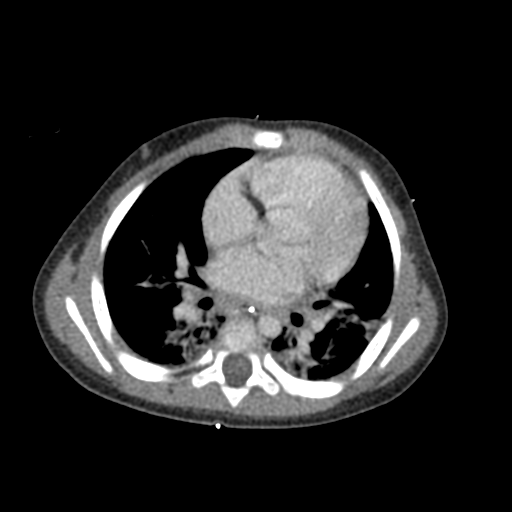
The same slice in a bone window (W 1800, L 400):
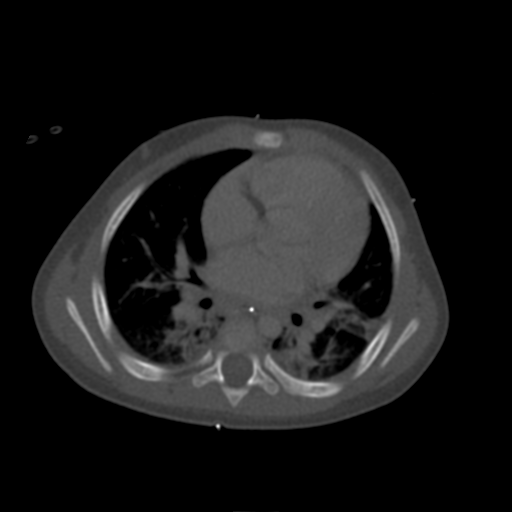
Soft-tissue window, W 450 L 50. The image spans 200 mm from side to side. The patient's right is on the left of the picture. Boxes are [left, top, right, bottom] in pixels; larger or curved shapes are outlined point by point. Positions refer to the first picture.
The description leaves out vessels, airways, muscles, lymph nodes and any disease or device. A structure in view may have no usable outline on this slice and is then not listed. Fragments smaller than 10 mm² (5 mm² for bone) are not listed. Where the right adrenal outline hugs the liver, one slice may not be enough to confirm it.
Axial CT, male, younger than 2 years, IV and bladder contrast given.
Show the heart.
Outline 276,150 315,151 329,156 357,182 368,206 367,234 347,271 321,291 277,308 245,295 211,288 202,278 202,270 209,257 202,229 206,198 230,171 254,156.
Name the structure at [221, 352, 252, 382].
Spinal canal.
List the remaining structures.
- Right lung: outline 230,148 248,150 251,154 225,173 203,200 199,220 205,245 204,260 192,262 182,241 177,243 172,275 179,300 171,308 173,326 164,332 163,339 163,345 177,353 172,359 155,361 136,351 112,319 104,284 108,247 130,209 155,180 190,158
- Esophagus: [225, 296, 262, 317]
- Left lung: [272, 337, 286, 350]; outline 370,206 383,224 391,252 393,286 389,303 378,319 363,325 367,343 353,362 330,377 315,377 310,372 317,364 311,351 316,335 331,322 345,326 359,320 353,307 332,293 355,264 364,245
- Skeleton: outline 67,297 69,297 76,305 83,323 87,328 100,353 110,365 111,371 108,372 102,366 85,336 68,313 66,308; outline 94,277 97,279 103,290 109,318 111,321 111,342 109,342 102,333 93,310 91,298 91,285; outline 141,184 143,185 141,191 118,223 113,233 108,239 105,247 102,250 102,235 112,213 121,201 131,191; outline 121,352 168,370 168,372 165,375 166,379 161,381 146,381 138,379 130,374 120,363 118,355; outline 221,351 227,352 222,360 221,365 221,370 224,376 224,386 236,389 244,388 246,386 246,382 252,374 252,360 249,355 255,354 259,359 261,369 277,384 279,388 277,392 272,395 260,385 252,385 248,389 247,393 234,406 223,392 222,385 217,381 209,381 199,387 196,387 192,383 192,378 211,366 214,363 217,354; [200, 351, 211, 363]; [254, 132, 281, 147]; outline 268,353 285,372 295,378 308,381 338,382 342,385 342,388 334,395 323,398 310,398 297,394 292,394 285,390 277,378 265,367 263,362 264,357; outline 388,320 391,321 391,327 385,343 371,365 362,374 355,378 353,375 356,371 362,354 380,328; outline 362,170 368,174 375,184 395,224 400,245 400,262 397,272 388,233 380,213 364,185 360,175 360,172; outline 413,318 416,318 419,322 417,329 401,345 388,362 383,367 381,367 380,364 382,360 405,327
- Outer skin contour: outline 224,117 299,119 333,125 369,143 396,170 412,202 442,286 446,325 429,364 395,398 369,410 311,426 212,426 166,418 108,400 74,380 51,355 37,325 34,293 39,272 63,232 103,182 138,147 183,124